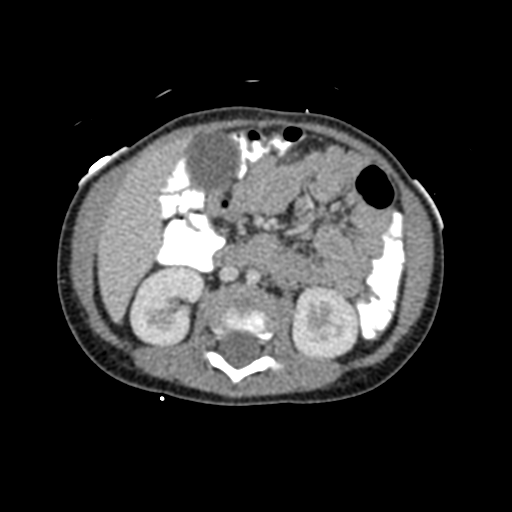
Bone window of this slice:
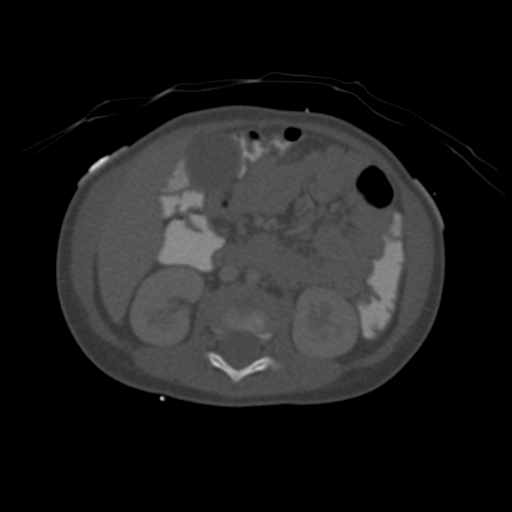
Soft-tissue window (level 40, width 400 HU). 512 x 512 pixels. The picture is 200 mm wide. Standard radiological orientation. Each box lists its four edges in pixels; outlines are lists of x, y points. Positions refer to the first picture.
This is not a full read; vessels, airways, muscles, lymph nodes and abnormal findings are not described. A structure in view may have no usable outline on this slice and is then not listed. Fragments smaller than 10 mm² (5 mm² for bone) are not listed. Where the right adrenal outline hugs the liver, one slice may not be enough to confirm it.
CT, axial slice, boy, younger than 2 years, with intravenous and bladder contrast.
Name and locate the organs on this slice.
Liver: outline (189, 135) (191, 139) (165, 173) (155, 193) (159, 241) (153, 264) (136, 283) (121, 319) (116, 323) (102, 300) (97, 273) (98, 245) (106, 214) (123, 177) (141, 156) (162, 144); 11.9 cm². Right kidney at outline (170, 267) (195, 270) (202, 276) (205, 284) (200, 296) (191, 305) (190, 325) (186, 335) (173, 345) (157, 347) (142, 341) (134, 334) (129, 313) (139, 284) (149, 275); 6.8 cm². The small intestine is at outline (183, 153) (185, 153) (185, 166) (189, 176) (192, 181) (204, 191) (203, 207) (192, 208) (184, 213) (172, 213) (164, 219) (161, 219) (158, 212) (156, 197) (158, 188) (169, 170); outline (329, 144) (359, 152) (379, 162) (388, 171) (397, 191) (389, 222) (378, 235) (382, 243) (381, 253) (369, 256) (371, 266) (363, 278) (365, 291) (353, 299) (327, 285) (314, 284) (285, 290) (268, 283) (262, 277) (258, 264) (238, 243) (254, 233) (263, 232) (309, 256) (314, 249) (313, 233) (321, 223) (349, 222) (350, 210) (342, 196) (325, 203) (316, 201) (316, 217) (310, 221) (294, 220) (293, 199) (282, 213) (242, 214) (231, 221) (234, 215) (231, 187) (243, 180) (263, 156) (274, 156) (279, 164) (284, 164) (322, 150); 27.3 cm². Large intestine at outline (211, 191) (227, 193) (233, 209) (228, 220) (215, 220) (227, 232) (228, 238) (225, 245) (211, 256) (214, 269) (204, 273) (190, 265) (159, 264) (156, 256) (160, 245) (161, 225) (170, 216) (183, 215) (191, 210) (202, 210) (206, 194); outline (286, 124) (298, 125) (305, 129) (306, 134) (301, 141) (282, 157) (270, 153) (263, 155) (254, 163) (243, 178) (237, 180) (235, 178) (240, 169) (241, 156) (235, 140) (228, 133) (237, 128) (253, 125) (267, 135) (276, 128); outline (394, 210) (402, 214) (404, 221) (405, 265) (391, 324) (379, 338) (371, 341) (365, 339) (361, 333) (356, 300) (367, 291) (365, 279) (373, 267) (370, 259) (373, 256) (382, 255) (384, 244) (380, 235) (388, 227); 15.0 cm². Gallbladder: left=187, top=131, right=239, bottom=188; 3.8 cm². Duodenum: left=213, top=245, right=257, bottom=269; 1.1 cm². The spinal canal is at left=219, top=331, right=259, bottom=368. Left kidney: outline (312, 286) (328, 288) (338, 293) (349, 302) (357, 316) (358, 332) (355, 342) (347, 352) (337, 357) (311, 357) (299, 351) (294, 345) (292, 326) (296, 303) (300, 294); 6.0 cm². Bones: outline (208, 352) (218, 354) (236, 370) (241, 369) (264, 356) (268, 356) (271, 358) (277, 364) (277, 367) (268, 366) (265, 369) (254, 371) (235, 382) (223, 370) (210, 363) (206, 355); left=237, top=314, right=263, bottom=332. Skin surface: outline (220, 107) (255, 107) (339, 119) (375, 139) (432, 200) (440, 218) (444, 259) (438, 305) (432, 323) (415, 352) (381, 384) (358, 395) (324, 402) (210, 404) (152, 392) (118, 380) (102, 370) (73, 335) (61, 305) (57, 260) (63, 222) (81, 180) (98, 161) (168, 121).